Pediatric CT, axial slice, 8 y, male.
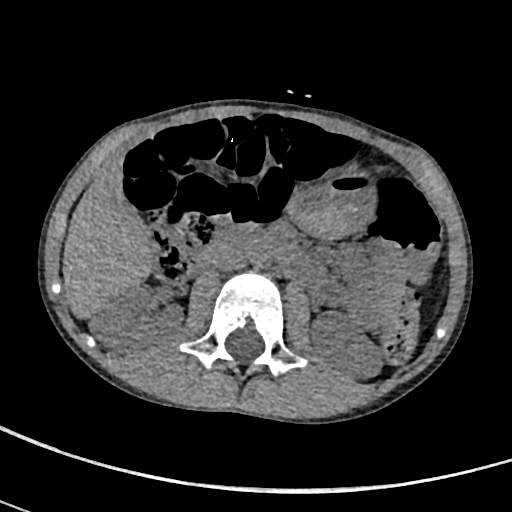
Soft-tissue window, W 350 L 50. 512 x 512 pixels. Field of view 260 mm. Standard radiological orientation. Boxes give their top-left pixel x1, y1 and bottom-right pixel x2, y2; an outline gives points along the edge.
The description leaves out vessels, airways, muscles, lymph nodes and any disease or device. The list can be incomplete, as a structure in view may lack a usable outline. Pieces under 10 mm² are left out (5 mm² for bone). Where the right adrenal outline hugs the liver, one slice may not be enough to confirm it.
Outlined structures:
[{"structure": "liver", "location": ["outline [115, 154, 118, 155, 119, 196, 143, 229, 150, 271, 143, 281, 81, 320, 71, 312, 64, 294, 66, 233, 81, 197]"]},
{"structure": "right kidney", "location": ["outline [144, 283, 169, 303, 182, 307, 181, 324, 167, 336, 137, 349, 117, 352, 106, 347, 93, 335, 88, 325, 89, 318]"]},
{"structure": "small intestine", "location": ["outline [259, 111, 296, 116, 355, 138, 361, 144, 360, 168, 339, 173, 302, 191, 298, 189, 296, 180, 278, 164, 271, 165, 256, 182, 228, 180, 225, 186, 229, 221, 237, 225, 263, 225, 283, 220, 318, 242, 373, 238, 394, 245, 402, 255, 406, 277, 399, 302, 376, 334, 367, 333, 345, 311, 318, 305, 290, 277, 261, 267, 227, 272, 209, 268, 190, 281, 190, 271, 215, 235, 216, 222, 205, 213, 181, 209, 171, 202, 151, 209, 133, 209, 123, 199, 119, 190, 120, 159, 126, 148, 140, 137, 157, 128, 186, 120]"]},
{"structure": "large intestine", "location": ["outline [167, 204, 172, 204, 179, 210, 206, 215, 215, 223, 213, 236, 192, 264, 185, 285, 169, 285, 154, 276, 148, 233, 134, 212, 155, 210]", "outline [274, 165, 281, 167, 295, 181, 291, 199, 284, 213, 278, 219, 267, 223, 240, 224, 232, 222, 230, 220, 227, 182, 244, 181, 257, 184]", "outline [386, 176, 402, 176, 416, 183, 443, 222, 443, 248, 429, 281, 424, 285, 409, 280, 405, 258, 395, 243, 363, 231, 378, 210, 378, 179]", "x1=379 y1=285 x2=421 y2=366"]},
{"structure": "spinal canal", "location": ["x1=226 y1=328 x2=263 y2=360"]},
{"structure": "stomach", "location": ["outline [355, 171, 367, 172, 377, 182, 375, 211, 361, 229, 345, 237, 319, 240, 306, 234, 291, 221, 288, 214, 290, 205, 302, 192, 336, 176]"]},
{"structure": "left kidney", "location": ["outline [324, 310, 335, 310, 346, 314, 378, 347, 382, 364, 374, 377, 364, 380, 348, 377, 330, 366, 316, 352, 312, 344, 311, 328, 316, 316]"]},
{"structure": "bones", "location": ["outline [242, 274, 262, 276, 276, 288, 281, 303, 283, 346, 299, 353, 306, 360, 304, 366, 278, 371, 275, 375, 266, 363, 255, 363, 265, 351, 264, 338, 255, 327, 237, 326, 233, 329, 224, 340, 224, 348, 231, 359, 216, 358, 209, 367, 195, 354, 180, 349, 183, 342, 193, 343, 207, 334, 223, 287]"]},
{"structure": "skin surface", "location": ["outline [216, 100, 291, 104, 344, 114, 417, 144, 433, 157, 447, 176, 463, 212, 471, 244, 473, 278, 467, 315, 457, 341, 437, 369, 386, 407, 337, 423, 297, 424, 237, 413, 160, 405, 131, 395, 96, 374, 71, 350, 52, 323, 38, 283, 38, 246, 47, 210, 71, 168, 92, 144, 120, 124, 165, 110]"]}]